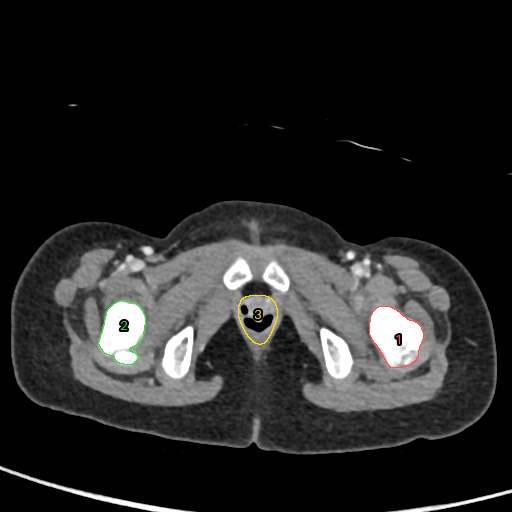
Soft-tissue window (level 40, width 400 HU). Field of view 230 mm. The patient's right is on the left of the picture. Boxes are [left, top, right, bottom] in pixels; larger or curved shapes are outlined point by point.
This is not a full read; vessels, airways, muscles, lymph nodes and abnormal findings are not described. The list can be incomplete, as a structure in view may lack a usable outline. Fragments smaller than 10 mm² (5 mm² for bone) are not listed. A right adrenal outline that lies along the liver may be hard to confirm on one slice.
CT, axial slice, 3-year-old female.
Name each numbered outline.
1: left proximal femur
2: right proximal femur
3: rectum
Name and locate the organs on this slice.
- Right proximal femur: outline 119,300 126,300 138,304 145,315 143,336 136,345 129,349 139,356 132,364 117,362 112,355 104,353 98,344 106,311 113,303
- Rectum: outline 249,295 268,296 275,302 277,308 277,318 273,329 267,340 261,344 253,342 247,336 238,317 238,305 240,300
- Left proximal femur: outline 378,306 390,306 421,326 423,339 419,347 418,356 411,364 402,367 390,367 371,339 369,335 370,315
- Other bones: outline 186,328 190,328 193,332 189,366 184,374 179,377 173,377 166,372 163,366 164,352 169,341; outline 238,260 242,260 245,262 249,269 250,276 247,280 237,287 230,288 225,283 224,276; [264, 263, 288, 290]; outline 323,329 328,330 340,338 346,344 349,351 351,357 351,366 348,373 342,377 333,376 326,366 320,336 320,333
- Outer skin contour: outline 235,200 268,202 301,210 358,242 407,237 431,243 454,256 477,284 493,326 497,373 493,396 484,413 467,428 443,438 384,449 300,455 200,445 123,431 49,409 25,394 12,366 11,301 24,266 48,237 81,222 110,222 159,234 199,210